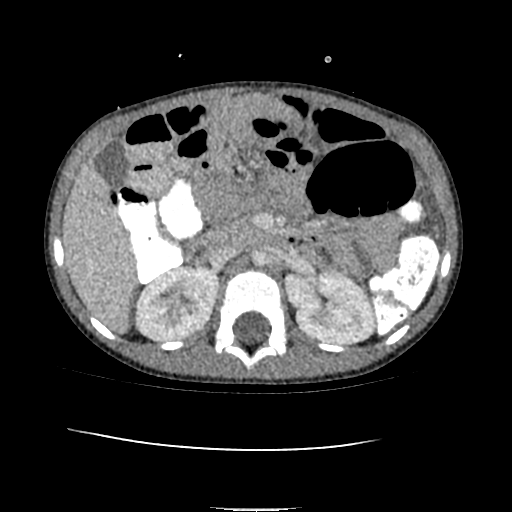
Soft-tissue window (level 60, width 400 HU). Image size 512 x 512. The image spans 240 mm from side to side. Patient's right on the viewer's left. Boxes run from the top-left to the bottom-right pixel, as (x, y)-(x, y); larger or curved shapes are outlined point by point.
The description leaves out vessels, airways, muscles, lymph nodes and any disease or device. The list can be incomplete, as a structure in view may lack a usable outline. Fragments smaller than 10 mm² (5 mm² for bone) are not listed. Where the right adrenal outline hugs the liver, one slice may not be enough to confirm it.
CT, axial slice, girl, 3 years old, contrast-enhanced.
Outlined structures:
| Structure | Location |
|---|---|
| Liver | outline (88, 162) (105, 188) (133, 257) (135, 286) (129, 329) (124, 334) (110, 329) (88, 308) (74, 287) (67, 266) (63, 241) (65, 209) (74, 182); 17.7 cm² |
| Gallbladder | outline (113, 138) (118, 138) (123, 142) (128, 157) (128, 174) (120, 185) (115, 186) (104, 183) (95, 173) (92, 164) (92, 158) (94, 154) (107, 141); 3.0 cm² |
| Large intestine | outline (122, 186) (147, 192) (152, 196) (161, 231) (178, 242) (183, 251) (180, 264) (142, 284) (138, 282) (134, 250) (109, 195) (110, 190); outline (377, 139) (394, 140) (410, 155) (425, 218) (414, 223) (392, 213) (348, 218) (312, 211) (304, 185) (318, 160) (338, 146); outline (409, 235) (424, 235) (434, 241) (439, 253) (437, 268) (429, 289) (418, 307) (389, 332) (380, 335) (376, 332) (376, 316) (369, 281) (374, 275) (396, 266) (402, 239); 34.5 cm² |
| Small intestine | outline (250, 92) (271, 92) (308, 103) (334, 106) (372, 120) (386, 130) (388, 135) (385, 137) (347, 141) (326, 149) (305, 176) (302, 192) (308, 208) (317, 216) (350, 220) (387, 215) (402, 218) (407, 230) (400, 238) (396, 262) (392, 267) (374, 270) (364, 278) (319, 267) (287, 243) (282, 232) (287, 216) (276, 210) (259, 210) (214, 223) (186, 238) (173, 237) (163, 230) (153, 194) (128, 183) (130, 158) (123, 136) (126, 126) (159, 110); 64.3 cm² |
| Right kidney | outline (181, 266) (203, 267) (215, 274) (218, 285) (211, 314) (201, 328) (187, 337) (169, 341) (149, 339) (138, 331) (135, 324) (136, 304) (140, 294) (157, 277); 10.7 cm² |
| Duodenum | outline (209, 233) (221, 234) (232, 238) (243, 238) (257, 234) (273, 233) (279, 234) (283, 238) (283, 243) (277, 248) (270, 245) (259, 245) (251, 247) (238, 247) (229, 244) (219, 245) (210, 251) (204, 263) (189, 263) (186, 257) (192, 242) (199, 236); 3.1 cm² |
| Pancreas | outline (240, 219) (247, 220) (262, 230) (262, 232) (244, 236) (233, 236) (224, 233) (210, 231) (221, 224); 1.3 cm² |
| Spinal canal | outline (245, 313) (258, 313) (264, 316) (267, 320) (269, 329) (266, 336) (261, 341) (256, 343) (246, 343) (237, 337) (234, 331) (234, 323) (240, 315) |
| Left kidney | outline (325, 271) (334, 271) (348, 277) (365, 294) (374, 318) (373, 330) (366, 338) (349, 344) (329, 343) (309, 335) (298, 325) (295, 308) (286, 294) (285, 279) (290, 274) (312, 278); 11.0 cm² |
| Bones | (54, 239)-(63, 265); (91, 318)-(113, 338); (162, 341)-(181, 349); outline (250, 271) (265, 274) (277, 285) (279, 303) (283, 313) (285, 350) (281, 354) (265, 355) (248, 366) (225, 349) (218, 352) (216, 335) (220, 326) (220, 311) (224, 304) (228, 283) (237, 275) with a hole (251, 309) (261, 312) (270, 321) (272, 330) (268, 346) (249, 358) (242, 350) (232, 345) (231, 327) (242, 312); (320, 343)-(342, 351); (386, 326)-(407, 343); (441, 254)-(449, 275) |
| Skin surface | outline (245, 80) (321, 87) (403, 116) (430, 137) (449, 169) (459, 201) (462, 226) (461, 263) (455, 286) (443, 311) (427, 332) (401, 355) (373, 372) (339, 381) (282, 386) (212, 385) (154, 377) (122, 363) (94, 344) (71, 320) (53, 289) (44, 253) (46, 207) (56, 172) (80, 134) (106, 114) (127, 106) (197, 86) |